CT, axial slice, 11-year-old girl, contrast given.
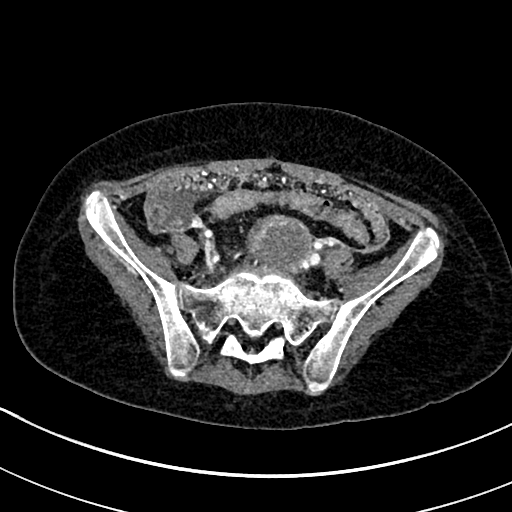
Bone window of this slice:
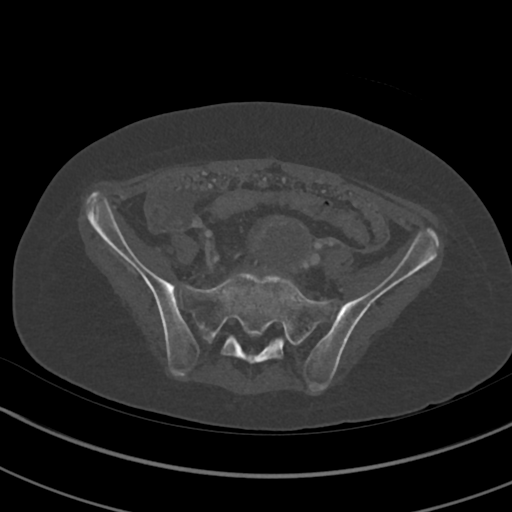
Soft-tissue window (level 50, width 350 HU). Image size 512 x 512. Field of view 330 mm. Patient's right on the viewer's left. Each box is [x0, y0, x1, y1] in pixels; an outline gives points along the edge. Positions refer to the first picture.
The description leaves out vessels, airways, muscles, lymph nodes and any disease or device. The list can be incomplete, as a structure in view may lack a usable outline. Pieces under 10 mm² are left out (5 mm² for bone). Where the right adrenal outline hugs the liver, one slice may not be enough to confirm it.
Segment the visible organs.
- Large bowel: outline 239,188 272,192 298,190 332,200 336,208 351,210 360,218 367,230 369,240 366,244 362,244 346,236 327,221 314,220 288,207 263,202 259,202 245,211 232,213 219,221 213,221 207,207 221,194; area 14.4 cm²
- Uterus with cervix: outline 272,214 297,218 309,232 309,255 294,269 281,270 268,267 256,260 246,250 246,238 252,225 259,219; area 12.2 cm²
- Bone: outline 96,191 99,193 97,202 103,205 103,200 106,199 125,242 137,259 175,287 179,313 193,339 201,348 194,370 185,377 173,376 167,370 166,341 156,300 151,290 140,273 101,237 87,218 86,211 89,204 86,201; outline 428,228 439,242 436,256 370,304 349,335 331,380 319,390 307,388 298,372 299,363 330,330 334,322 332,319 317,323 295,345 286,338 284,327 277,321 260,334 252,335 233,316 208,341 202,337 194,315 181,304 180,286 185,283 205,290 241,273 250,273 259,279 276,275 289,280 310,300 332,300 335,316 346,302 379,285 396,268 417,235; outline 231,335 238,342 242,351 247,355 256,355 270,342 277,338 281,338 283,340 282,355 280,357 273,357 260,362 251,363 245,359 233,355 223,354 223,346 227,338
- Body surface (skin): outline 232,102 276,102 347,112 404,136 455,172 488,212 510,255 510,358 470,389 408,415 286,431 206,425 129,407 74,385 38,363 24,346 16,328 12,281 20,240 51,181 82,150 130,124 170,112